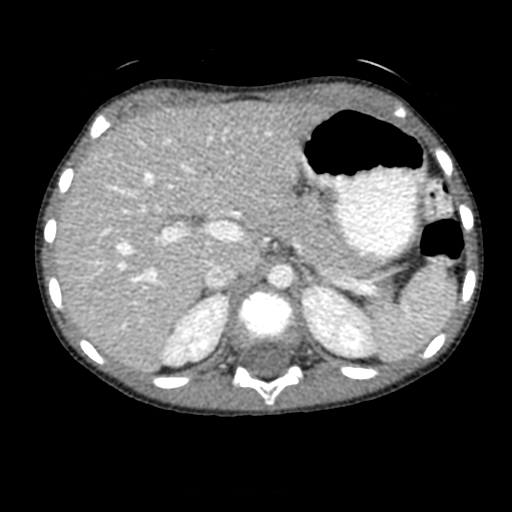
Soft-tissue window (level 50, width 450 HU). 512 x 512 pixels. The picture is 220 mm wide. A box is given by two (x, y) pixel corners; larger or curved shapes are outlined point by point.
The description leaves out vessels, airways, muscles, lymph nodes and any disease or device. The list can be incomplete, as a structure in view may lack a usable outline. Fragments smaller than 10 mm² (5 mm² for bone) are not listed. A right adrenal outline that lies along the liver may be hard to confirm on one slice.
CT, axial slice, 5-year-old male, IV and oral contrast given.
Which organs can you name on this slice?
Vertebral canal, liver, spleen, stomach, pancreas, large bowel, right kidney and left kidney.
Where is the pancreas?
Outline (288, 208) (299, 210) (317, 221) (329, 234) (338, 249) (355, 262) (380, 272) (374, 277) (358, 277) (336, 266) (301, 237) (283, 227) (271, 225) (255, 229) (248, 223) (248, 217) (252, 214) (274, 213); area 4.6 cm².
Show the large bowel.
Outline (432, 176) (441, 178) (445, 182) (464, 237) (462, 258) (457, 263) (443, 267) (430, 265) (414, 255) (423, 224) (424, 194); area 5.8 cm².
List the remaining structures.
- Vertebral canal: (247, 342)-(288, 376)
- Liver: outline (242, 101) (318, 103) (330, 108) (320, 114) (283, 154) (281, 163) (286, 185) (283, 201) (274, 209) (252, 210) (241, 217) (243, 229) (260, 247) (261, 259) (257, 267) (225, 288) (207, 292) (191, 303) (171, 326) (151, 369) (138, 369) (116, 361) (86, 338) (64, 301) (58, 272) (57, 238) (67, 195) (89, 154) (120, 124) (153, 112); area 80.3 cm²
- Spleen: outline (427, 268) (444, 270) (451, 276) (456, 294) (454, 308) (439, 330) (419, 348) (397, 361) (385, 361) (378, 352) (375, 325) (366, 308) (373, 304) (394, 303) (410, 280); area 9.4 cm²
- Stomach: outline (346, 107) (367, 110) (400, 124) (417, 137) (426, 153) (427, 166) (415, 238) (400, 257) (380, 265) (367, 265) (350, 254) (336, 229) (330, 198) (303, 173) (292, 185) (284, 166) (286, 155) (317, 121) (334, 110); area 27.6 cm²
- Right kidney: outline (216, 293) (227, 298) (228, 310) (223, 330) (213, 351) (203, 359) (189, 362) (182, 367) (172, 368) (163, 365) (160, 362) (160, 355) (176, 324) (193, 305); area 5.9 cm²
- Left kidney: outline (314, 286) (332, 290) (366, 315) (375, 335) (375, 346) (371, 353) (361, 358) (344, 357) (328, 349) (314, 337) (308, 327) (302, 307) (303, 293); area 6.7 cm²
- Bone: (44, 219)-(56, 242); (49, 278)-(61, 307); (59, 169)-(73, 192); (80, 340)-(103, 363); (91, 116)-(109, 137); (154, 377)-(188, 388); outline (294, 366) (296, 366) (301, 372) (301, 376) (298, 378) (297, 383) (285, 386) (275, 396) (273, 402) (270, 404) (266, 402) (265, 398) (256, 389) (248, 386) (243, 387) (239, 384) (234, 383) (236, 371) (239, 367) (243, 368) (252, 378) (268, 384) (285, 375) (288, 372) (288, 370); (239, 292)-(291, 337); (341, 366)-(376, 379); (395, 108)-(405, 116); (423, 334)-(444, 357); (436, 150)-(452, 175); (459, 205)-(473, 229); (462, 270)-(475, 302)
- Body surface (skin): outline (325, 75) (370, 80) (401, 96) (444, 141) (468, 183) (480, 222) (482, 280) (471, 321) (452, 353) (421, 378) (368, 401) (319, 411) (255, 416) (197, 415) (155, 407) (118, 391) (81, 365) (62, 345) (47, 317) (36, 276) (34, 244) (38, 213) (48, 183) (94, 111) (123, 90) (155, 79) (259, 85)